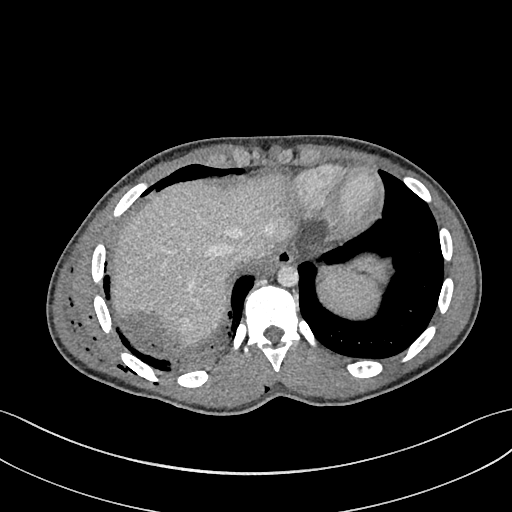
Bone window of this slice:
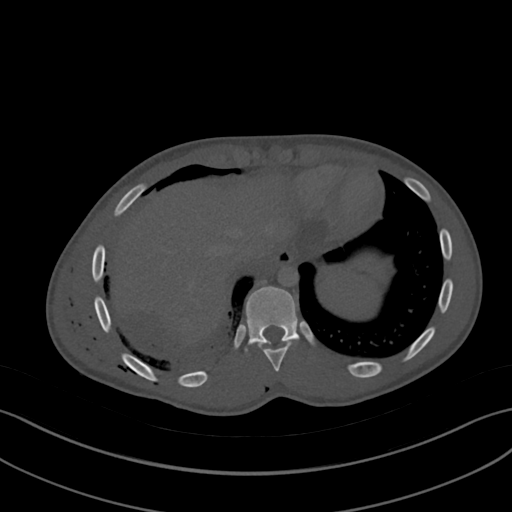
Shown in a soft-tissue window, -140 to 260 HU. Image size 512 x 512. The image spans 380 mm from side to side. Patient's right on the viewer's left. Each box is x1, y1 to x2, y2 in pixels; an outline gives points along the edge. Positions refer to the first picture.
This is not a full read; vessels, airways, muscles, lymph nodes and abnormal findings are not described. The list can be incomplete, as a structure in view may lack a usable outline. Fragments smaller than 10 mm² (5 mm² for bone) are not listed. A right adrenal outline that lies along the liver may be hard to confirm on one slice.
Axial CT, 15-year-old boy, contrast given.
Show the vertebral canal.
At x1=265 y1=326 x2=282 y2=341.
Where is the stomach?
Outline [324, 265, 342, 265, 344, 267, 343, 269, 332, 271, 316, 281, 317, 271, 321, 266]; area 1.3 cm².
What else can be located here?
- Liver: outline [271, 169, 295, 172, 285, 190, 285, 205, 297, 223, 297, 233, 291, 243, 273, 246, 235, 277, 229, 289, 227, 318, 220, 340, 197, 353, 175, 358, 155, 357, 134, 347, 116, 321, 110, 281, 116, 243, 131, 214, 147, 198, 174, 184]; outline [366, 254, 375, 256, 388, 264, 389, 278, 386, 283, 380, 283, 372, 275, 368, 273, 347, 267, 347, 264, 350, 261, 358, 256]; area 133.7 cm²
- Right lung: outline [191, 164, 199, 164, 209, 168, 219, 168, 222, 170, 226, 170, 229, 168, 237, 169, 239, 171, 235, 173, 226, 173, 224, 175, 206, 175, 204, 177, 196, 177, 194, 179, 186, 179, 184, 181, 176, 181, 174, 183, 162, 187, 159, 190, 157, 190, 155, 187, 153, 188, 153, 186, 157, 182, 166, 178, 177, 170, 185, 166, 189, 166]; outline [244, 276, 251, 277, 253, 283, 243, 298, 241, 310, 237, 313, 238, 314, 235, 314, 234, 308, 232, 306, 232, 291, 236, 283]; area 7.2 cm²
- Esophagus: x1=272 y1=247 x2=295 y2=266; area 2.1 cm²
- Heart: outline [326, 163, 366, 166, 377, 174, 381, 182, 382, 204, 378, 216, 353, 236, 339, 238, 309, 228, 288, 203, 292, 180, 301, 172]; area 31.5 cm²
- Left lung: outline [381, 171, 401, 181, 427, 205, 437, 227, 443, 278, 435, 308, 425, 328, 404, 349, 387, 357, 345, 355, 319, 341, 302, 316, 298, 267, 304, 262, 315, 267, 315, 296, 321, 306, 333, 315, 350, 322, 365, 322, 378, 314, 396, 273, 393, 257, 371, 248, 362, 249, 344, 261, 327, 263, 324, 256, 359, 238, 382, 218, 386, 190]; area 69.1 cm²
- Spleen: x1=317 y1=271 x2=380 y2=318; area 13.3 cm²
- Bone: x1=91 y1=244 x2=105 y2=282; outline [96, 296, 99, 296, 104, 301, 110, 316, 111, 325, 109, 331, 107, 332, 105, 332, 102, 329, 94, 309, 93, 303]; outline [138, 184, 144, 184, 146, 187, 123, 212, 118, 216, 115, 216, 114, 210, 118, 202, 130, 189]; outline [123, 353, 130, 354, 150, 367, 157, 380, 151, 381, 146, 379, 126, 365, 121, 358, 121, 355]; x1=178 y1=370 x2=208 y2=387; outline [263, 286, 281, 288, 291, 295, 296, 304, 297, 322, 306, 323, 314, 342, 312, 344, 308, 341, 298, 325, 296, 332, 299, 338, 292, 341, 277, 371, 256, 342, 248, 343, 250, 337, 247, 330, 238, 347, 234, 347, 238, 327, 240, 324, 247, 326, 247, 298] with a hole [271, 324, 284, 331, 281, 340, 286, 344, 274, 350, 261, 346, 270, 342, 264, 337, 263, 331]; x1=348 y1=361 x2=381 y2=378; outline [432, 326, 434, 327, 435, 331, 431, 339, 413, 357, 403, 361, 410, 346, 425, 330]; outline [408, 177, 416, 179, 427, 189, 430, 195, 429, 201, 423, 199, 405, 183, 404, 179]; x1=438 y1=278 x2=453 y2=313; x1=440 y1=228 x2=452 y2=260
- Body surface (skin): outline [302, 134, 342, 136, 386, 148, 428, 174, 461, 213, 479, 258, 481, 296, 469, 332, 445, 360, 404, 385, 355, 403, 314, 405, 290, 397, 274, 397, 244, 413, 212, 415, 102, 383, 85, 375, 65, 359, 48, 327, 46, 304, 50, 281, 67, 244, 114, 184, 145, 160, 180, 144, 210, 138]